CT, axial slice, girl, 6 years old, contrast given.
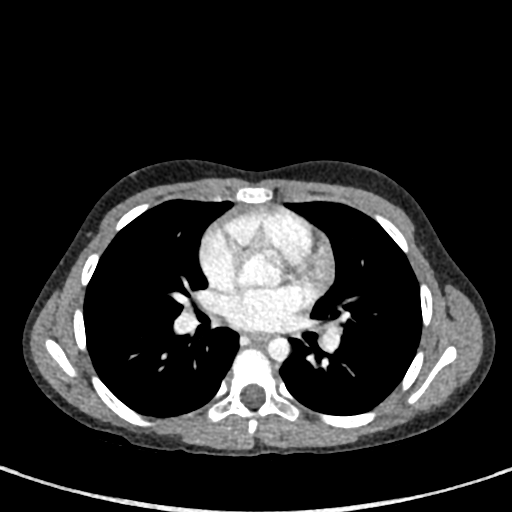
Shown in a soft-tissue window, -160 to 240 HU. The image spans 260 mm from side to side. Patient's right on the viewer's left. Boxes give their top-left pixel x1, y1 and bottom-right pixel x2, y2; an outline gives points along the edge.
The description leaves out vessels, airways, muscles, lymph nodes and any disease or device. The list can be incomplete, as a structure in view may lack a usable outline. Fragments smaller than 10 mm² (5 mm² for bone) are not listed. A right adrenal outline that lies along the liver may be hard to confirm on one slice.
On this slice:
The right lung is at outline [171, 200, 228, 203, 199, 239, 197, 262, 206, 285, 192, 287, 181, 275, 185, 292, 174, 290, 168, 294, 181, 305, 173, 320, 172, 331, 176, 336, 193, 338, 201, 320, 206, 318, 211, 329, 227, 328, 237, 335, 237, 350, 208, 401, 185, 413, 156, 416, 140, 413, 128, 406, 99, 376, 86, 342, 84, 301, 98, 262, 116, 235, 148, 210]; area 56.9 cm². Right nipple area at x1=125 y1=170 x2=141 y2=183. Heart at outline [274, 205, 309, 223, 319, 238, 322, 250, 323, 276, 317, 298, 300, 324, 284, 333, 257, 331, 232, 324, 212, 297, 199, 257, 203, 241, 215, 227, 240, 214]; area 31.6 cm². Thymus at outline [269, 202, 275, 203, 263, 205, 248, 211, 238, 213, 218, 223, 207, 233, 203, 239, 207, 228, 214, 221, 238, 204, 262, 204]; area 1.1 cm². Vertebral canal: x1=239 y1=384 x2=265 y2=408. The esophagus is at x1=249 y1=331 x2=275 y2=349. Left lung at outline [312, 202, 340, 204, 370, 218, 403, 253, 419, 289, 421, 326, 415, 352, 394, 387, 372, 407, 359, 413, 326, 413, 305, 405, 290, 392, 281, 373, 294, 354, 296, 340, 309, 350, 303, 358, 312, 368, 327, 374, 330, 357, 340, 349, 348, 322, 358, 322, 346, 307, 364, 297, 363, 293, 344, 297, 333, 305, 336, 313, 314, 312, 316, 304, 336, 281, 336, 258, 328, 234, 295, 209, 296, 205] with a hole [338, 359, 345, 361, 355, 372, 354, 378]; area 42.9 cm². Bone: outline [47, 340, 53, 341, 62, 350, 66, 359, 73, 368, 73, 375, 68, 374, 48, 351, 46, 347]; x1=74 y1=310 x2=85 y2=348; x1=81 y1=254 x2=97 y2=284; outline [93, 378, 97, 378, 119, 401, 136, 414, 141, 420, 148, 424, 135, 424, 118, 415, 100, 397, 94, 386]; outline [144, 204, 146, 204, 147, 207, 143, 211, 119, 229, 116, 228, 118, 222, 125, 214, 132, 209]; outline [246, 350, 258, 351, 266, 359, 270, 375, 275, 382, 275, 392, 297, 410, 298, 413, 295, 419, 290, 420, 277, 413, 261, 415, 258, 412, 266, 401, 266, 394, 264, 388, 257, 383, 248, 383, 239, 393, 240, 402, 251, 415, 241, 416, 236, 413, 230, 413, 216, 421, 209, 416, 210, 409, 230, 394, 234, 377, 234, 364, 237, 357]; x1=237 y1=188 x2=268 y2=203; x1=248 y1=420 x2=256 y2=433; x1=323 y1=413 x2=373 y2=428; outline [377, 216, 390, 222, 400, 232, 406, 241, 406, 251, 394, 240, 381, 225, 376, 218]; x1=403 y1=353 x2=422 y2=389; outline [450, 346, 452, 346, 456, 351, 455, 358, 451, 362, 444, 365, 436, 373, 423, 393, 414, 402, 410, 403, 408, 400, 410, 397, 422, 386, 443, 353]; x1=421 y1=285 x2=432 y2=324. Body surface (skin): outline [180, 159, 204, 160, 249, 170, 317, 160, 343, 161, 372, 168, 400, 185, 419, 205, 447, 252, 478, 292, 489, 314, 494, 332, 493, 357, 472, 396, 436, 427, 388, 445, 341, 455, 281, 454, 243, 459, 143, 450, 113, 435, 91, 429, 62, 411, 39, 388, 26, 365, 23, 333, 30, 311, 102, 195, 123, 177, 140, 168].